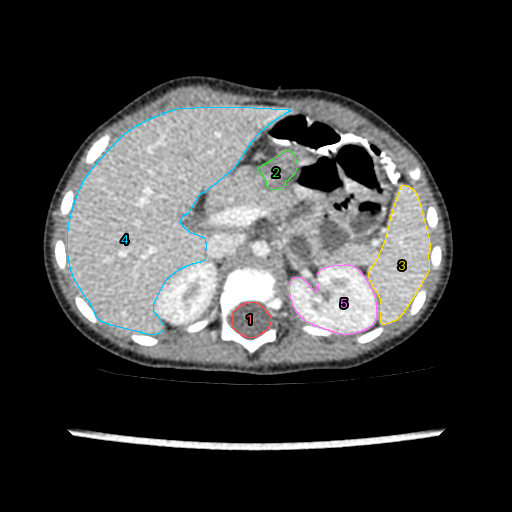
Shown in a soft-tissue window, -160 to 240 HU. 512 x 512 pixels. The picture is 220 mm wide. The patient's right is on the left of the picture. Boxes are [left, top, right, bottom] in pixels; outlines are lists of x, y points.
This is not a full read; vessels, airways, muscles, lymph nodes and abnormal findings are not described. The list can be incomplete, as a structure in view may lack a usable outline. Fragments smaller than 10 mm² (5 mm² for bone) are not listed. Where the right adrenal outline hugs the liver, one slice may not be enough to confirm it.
Transverse CT slice, 2-year-old male, with intravenous and oral contrast.
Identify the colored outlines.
1: spinal canal
2: stomach
3: spleen
4: liver
5: left kidney
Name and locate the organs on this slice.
- Liver: outline 194,107 291,111 262,130 235,167 201,193 181,218 180,222 186,229 205,238 205,259 179,269 163,284 153,304 163,330 146,334 102,322 75,282 68,262 68,222 77,192 91,168 128,130 164,112
- Right kidney: outline 209,261 216,269 216,283 213,296 204,311 196,319 183,325 174,325 162,318 156,312 155,304 168,280 185,268
- Gallbladder: [188, 219, 196, 228]
- Duodenum: outline 242,166 250,166 253,168 259,176 259,181 240,186 207,205 204,205 204,201 208,192; outline 290,230 305,231 314,239 318,247 318,252 312,261 305,264 301,264 296,262 290,256 283,238 284,234
- Pancreas: outline 260,182 268,191 288,192 293,196 293,202 286,207 274,210 264,209 256,203 240,203 211,212 208,212 206,210 209,206 227,195; outline 355,247 370,248 375,250 377,253 373,261 367,266 348,262 334,263 321,266 315,265 316,259 320,255 332,257
- Spinal canal: outline 246,302 258,303 266,310 271,317 271,322 268,328 264,332 254,337 246,337 237,332 232,326 233,311 238,306
- Small intestine: [248, 148, 268, 164]; outline 343,144 357,144 365,148 384,171 393,191 378,228 363,241 325,255 312,233 302,228 279,232 266,214 288,208 296,200 290,191 284,189 298,170 296,148 313,155 333,156
- Stomach: outline 285,150 289,150 294,154 297,163 297,168 294,174 285,182 283,187 280,189 269,189 266,186 265,179 257,168 276,157
- Large intestine: outline 292,112 303,112 317,116 332,122 344,132 359,134 379,145 392,157 400,171 397,185 391,183 381,164 366,147 359,143 343,143 334,154 325,155 312,153 302,147 277,146 270,142 262,133 278,119
- Left kidney: outline 344,264 352,265 362,273 376,301 376,318 373,324 362,331 349,334 330,331 305,321 294,309 289,294 292,278 303,278 315,291 318,288 317,274 321,268
- Spleen: outline 401,185 409,186 415,191 421,206 430,243 429,270 400,317 382,324 380,299 369,280 368,272 384,242
- Bones: [55, 241, 66, 268]; [61, 191, 73, 214]; [76, 297, 96, 322]; [86, 135, 108, 163]; [132, 335, 157, 345]; [188, 320, 207, 332]; outline 248,268 257,270 273,278 272,298 278,298 281,302 279,307 273,308 268,305 268,300 244,300 235,305 225,316 227,324 247,340 253,340 269,330 275,331 275,338 272,341 261,344 253,351 250,351 236,341 225,340 221,336 224,321 220,298 224,291 224,285 232,272; [304, 325, 329, 335]; [358, 328, 382, 343]; [410, 291, 425, 314]; [412, 172, 418, 177]; [427, 207, 437, 227]; [431, 246, 441, 266]
- Skin surface: outline 188,76 214,77 257,87 333,92 376,113 417,151 445,203 452,235 452,261 439,301 414,333 382,355 355,367 255,376 142,366 103,349 71,322 55,297 44,262 46,217 58,182 75,152 102,123 146,91